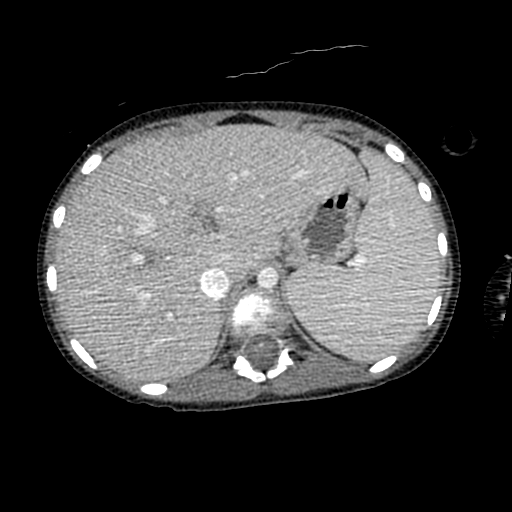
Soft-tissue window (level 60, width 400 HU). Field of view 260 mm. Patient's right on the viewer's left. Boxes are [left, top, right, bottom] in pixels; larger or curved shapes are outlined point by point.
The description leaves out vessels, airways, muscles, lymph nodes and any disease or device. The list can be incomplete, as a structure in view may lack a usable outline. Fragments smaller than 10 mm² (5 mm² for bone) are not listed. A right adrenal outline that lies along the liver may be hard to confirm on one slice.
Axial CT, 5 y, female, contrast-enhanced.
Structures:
Liver at outline 234,125 307,132 344,146 356,156 365,174 365,194 348,185 339,186 305,206 275,254 233,283 223,308 213,351 199,368 170,379 143,379 108,367 87,351 74,334 58,284 60,234 74,196 107,158 136,140 163,133; area 124.9 cm². The vertebral canal is at [246, 335, 278, 368]. Stomach: outline 342,188 353,190 359,197 354,250 337,263 289,266 284,261 281,250 301,215 324,196; area 11.3 cm². The spleen is at outline 365,147 375,148 395,161 413,182 433,223 440,263 439,287 423,328 406,345 376,361 346,358 321,345 298,321 284,286 286,278 296,270 316,267 357,270 366,264 366,254 357,241 358,223 371,185 370,172 359,158; area 47.3 cm². The bone is at [47, 266, 56, 290]; [53, 206, 65, 227]; [71, 339, 96, 368]; [82, 154, 101, 173]; [141, 383, 166, 395]; outline 250,294 257,296 259,300 267,300 263,304 264,308 268,308 266,311 267,312 266,313 259,311 260,307 258,306 252,312 251,319 243,320 241,323 236,323 236,321 233,318 233,314 235,311 234,309 240,302 240,299 242,299 245,296 249,297; outline 239,356 243,357 255,372 263,374 265,378 260,381 253,381 244,375 240,375 234,367 234,364; [268, 349, 292, 377]; [370, 356, 395, 372]; [386, 144, 403, 161]; [418, 182, 430, 201]; [427, 296, 441, 324]; [437, 233, 447, 255]. The body surface (skin) is at outline 214,100 289,100 348,108 388,128 423,161 437,181 453,218 461,279 447,330 435,350 418,367 376,387 324,399 225,411 178,411 134,403 113,395 81,375 64,358 44,319 36,279 38,238 52,195 76,159 99,136 117,124 156,108.